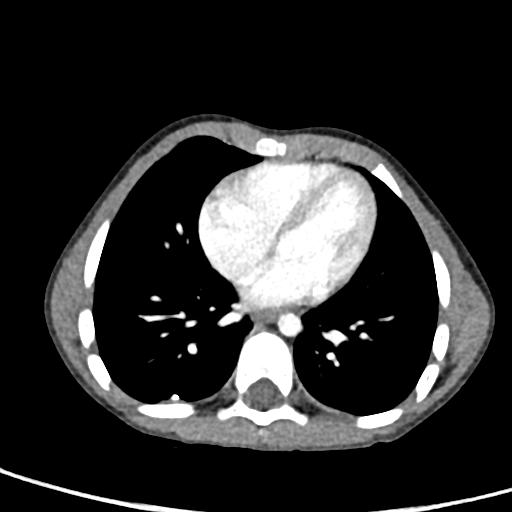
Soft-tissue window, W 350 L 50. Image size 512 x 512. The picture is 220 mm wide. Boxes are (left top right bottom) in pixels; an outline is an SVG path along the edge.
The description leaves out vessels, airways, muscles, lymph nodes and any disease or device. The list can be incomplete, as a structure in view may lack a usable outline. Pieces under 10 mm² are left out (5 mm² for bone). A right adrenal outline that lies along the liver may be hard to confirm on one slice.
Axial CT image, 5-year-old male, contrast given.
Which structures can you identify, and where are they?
- Spinal canal: (248 381 278 409)
- Right lung: outline M199 136L214 138L256 158L252 163L222 175L205 194L197 212L199 247L209 268L231 287L235 295L229 309L214 321V325L227 328L246 319L251 324L248 329L242 328L231 372L212 393L185 399L174 391L156 401H143L114 380L100 354L94 322L98 267L108 233L136 185L157 162L183 142Z with a hole M177 219L190 233L188 246L173 228Z with a hole M151 293L161 295L165 303L154 305L147 299Z with a hole M180 308L189 317H198L200 323L185 330L180 320L146 324L135 316L137 313H174Z with a hole M190 339L198 340L200 351L196 356L185 351V344Z
- Left lung: outline M365 173L381 181L405 205L417 224L433 264L437 317L427 360L409 393L389 409L361 415L328 405L307 390L294 363V344L304 331V315L343 291L370 251L377 226L378 203Z with a hole M332 328L348 337L338 347L321 335L323 330Z with a hole M331 350L337 356L338 366L325 357Z
- Heart: outline M276 162L331 163L357 172L373 193L375 221L364 255L349 278L331 295L314 304L250 307L232 282L208 259L199 236L200 212L211 191L228 176Z
- Esophagus: (254 309 275 324)
- Bones: (78 310 94 347); outline M106 221L108 223V227L97 267L91 283L89 286H87L84 280L86 258L90 246L98 230Z; (88 355 109 389); (139 403 192 418); outline M239 399L247 407L259 412H266L271 409H276L284 405H287L295 412L303 416L306 419V421L305 423L301 424L292 419L279 418L273 420L266 425H260L251 419L240 415H233L224 419H221L218 416L220 412L230 408Z; outline M262 332L278 337L288 349L292 371L291 386L286 395L282 393L275 383L265 376L252 382L241 393L236 385L237 368L242 349L251 337Z; (256 138 285 155); (358 409 401 428); outline M379 164H381L393 178L401 194L400 196L372 172Z; (416 364 438 401); (433 252 450 306); (433 324 448 360)
- Skin surface: outline M208 114L276 128L332 127L367 138L406 169L470 253L493 302L494 323L489 343L459 390L406 433L367 449L333 455L267 454L181 443L147 434L121 420L96 401L65 365L48 330L44 307L48 281L62 250L115 175L149 138L177 121Z